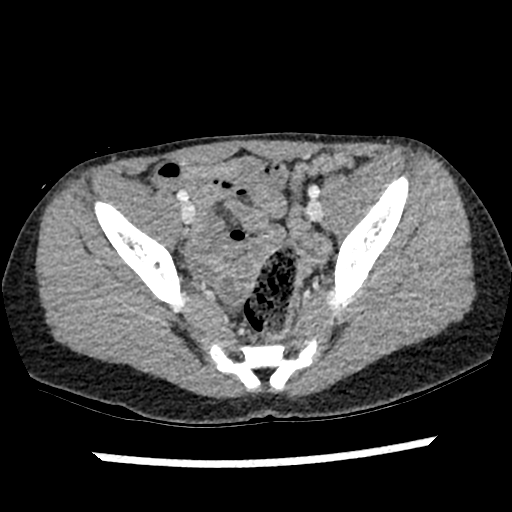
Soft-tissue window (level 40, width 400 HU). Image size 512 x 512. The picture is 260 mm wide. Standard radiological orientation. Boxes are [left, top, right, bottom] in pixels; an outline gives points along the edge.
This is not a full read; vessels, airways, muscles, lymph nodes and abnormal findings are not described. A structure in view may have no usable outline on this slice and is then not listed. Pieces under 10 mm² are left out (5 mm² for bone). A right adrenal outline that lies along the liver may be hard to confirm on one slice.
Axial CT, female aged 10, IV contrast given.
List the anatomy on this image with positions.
Small bowel: outline 244,155 276,160 287,167 288,206 282,223 286,236 262,258 239,308 229,312 205,278 197,280 192,276 185,260 184,234 198,213 189,191 186,188 176,191 156,186 151,181 151,171 163,161 199,165 with a hole 245,193 252,200 251,206 237,198 with a hole 220,200 240,221 240,229 228,230 224,220 214,211 213,205; area 31.6 cm². Rectum: outline 290,238 296,242 299,249 299,273 293,314 287,330 281,337 261,336 252,332 246,325 242,314 243,301 265,258; area 10.2 cm². Large bowel at outline 329,151 345,152 353,158 355,164 342,171 325,173 314,178 308,176 305,179 302,196 303,217 331,242 332,252 329,259 300,285 301,248 285,224 285,218 290,210 290,177 292,169 297,163 309,161 319,154; area 8.7 cm². Bone at outline 97,202 111,205 133,226 163,246 169,253 179,280 180,296 177,303 172,305 157,297 123,260 98,221 95,212; outline 313,340 315,340 316,347 311,357 311,363 294,370 280,389 275,388 270,383 271,376 279,367 277,365 252,367 250,370 259,381 259,384 254,388 248,388 236,374 219,370 210,353 211,347 215,344 235,364 245,361 245,355 241,349 244,347 279,345 283,347 281,358 283,360 295,360 308,343; outline 401,177 407,181 407,196 390,240 375,259 358,289 351,296 337,303 335,267 343,241 376,204 387,187. Body surface (skin): outline 273,132 406,137 432,148 461,174 486,208 510,252 510,300 487,358 446,385 374,411 326,420 263,418 226,427 157,423 123,409 55,389 36,379 22,358 1,299 1,272 22,226 45,193 72,168 106,154 192,138.